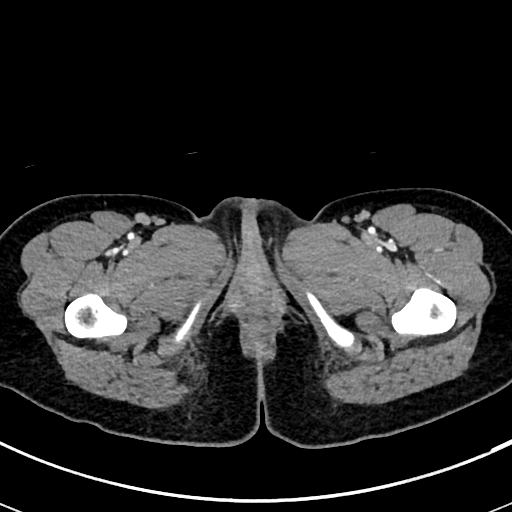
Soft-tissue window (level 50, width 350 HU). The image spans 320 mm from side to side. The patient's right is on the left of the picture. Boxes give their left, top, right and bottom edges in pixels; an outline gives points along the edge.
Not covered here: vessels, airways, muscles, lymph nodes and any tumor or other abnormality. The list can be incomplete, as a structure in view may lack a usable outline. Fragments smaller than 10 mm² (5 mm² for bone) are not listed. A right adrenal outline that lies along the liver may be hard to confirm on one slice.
Pediatric CT, axial slice, 16 y, girl, contrast given.
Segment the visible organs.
[{"structure": "upper right femur", "location": ["outline (85, 294) (97, 294) (110, 309) (123, 314) (127, 319) (125, 331) (116, 335) (87, 338) (79, 338) (72, 335) (65, 326) (65, 310) (72, 301)"], "area": "area 8.2 cm²"},
{"structure": "upper left femur", "location": ["outline (420, 287) (439, 292) (455, 304) (457, 312) (456, 320) (454, 326) (449, 331) (428, 335) (400, 334) (394, 330) (391, 323) (392, 315) (399, 311) (409, 300) (413, 291)"], "area": "area 9.3 cm²"},
{"structure": "remaining bones", "location": ["outline (197, 305) (197, 311) (188, 329) (182, 337) (179, 340) (177, 340) (176, 336)", "outline (308, 294) (311, 294) (317, 300) (326, 314) (336, 325) (352, 335) (352, 342) (348, 346) (339, 344) (328, 333) (321, 319) (311, 304)"]},
{"structure": "body surface (skin)", "location": ["outline (390, 188) (437, 188) (455, 192) (481, 204) (510, 226) (510, 386) (433, 423) (395, 435) (323, 449) (299, 447) (265, 430) (228, 447) (188, 447) (129, 439) (64, 419) (1, 389) (0, 233) (35, 206) (74, 194) (143, 194) (171, 200) (196, 213) (204, 213) (227, 198) (242, 196) (273, 200) (301, 216) (311, 216) (345, 196)"]}]